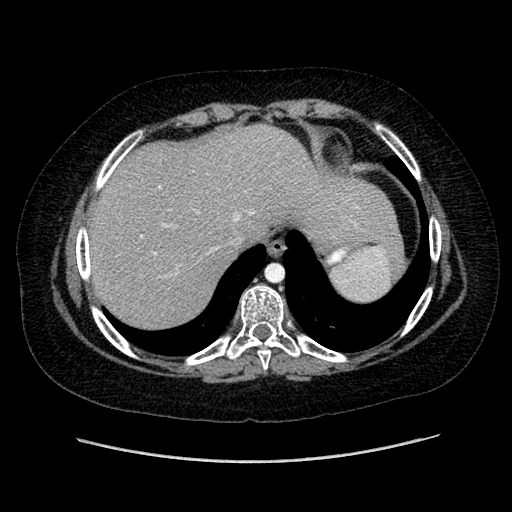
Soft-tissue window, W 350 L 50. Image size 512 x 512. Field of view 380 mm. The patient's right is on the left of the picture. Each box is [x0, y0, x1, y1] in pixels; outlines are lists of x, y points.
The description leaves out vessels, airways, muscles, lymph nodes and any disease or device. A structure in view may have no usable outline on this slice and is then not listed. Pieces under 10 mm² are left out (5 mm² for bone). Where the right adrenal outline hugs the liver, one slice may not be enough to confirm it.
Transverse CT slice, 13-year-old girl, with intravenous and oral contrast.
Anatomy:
Liver: outline 227,124 265,124 279,128 302,145 311,164 323,178 359,178 381,190 391,206 403,246 401,276 394,275 391,254 378,241 356,237 331,249 321,249 302,228 285,226 242,251 219,277 204,309 191,319 162,329 143,329 116,317 98,294 91,261 92,219 104,187 116,169 143,145 153,141 192,140. Right lung at outline 259,245 265,249 263,266 239,295 235,310 223,330 198,351 183,355 152,351 126,338 109,319 109,316 112,316 122,324 144,332 159,332 183,326 196,319 208,307 226,271 246,251. The spinal canal is at [254, 325, 271, 339]. Esophagus at [267, 240, 286, 257]. The left lung is at outline 392,156 404,164 419,189 427,224 427,280 405,320 388,337 357,351 331,349 304,330 288,305 283,259 288,249 286,237 291,232 303,237 332,290 345,302 367,306 385,297 413,263 422,235 416,198 386,164. Stomach at outline 356,242 360,243 359,246 343,259 333,265 325,265 324,259 335,248 343,244. The spleen is at outline 374,247 385,251 391,279 389,287 381,295 369,301 360,302 344,296 337,290 331,279 332,269 354,253 365,248. Skeleton at [76, 230, 90, 278]; outline 93,308 98,310 126,341 127,347 134,356 129,355 117,348 104,335 94,318; outline 137,130 143,131 142,136 132,145 118,162 102,185 98,187 98,177 106,160 126,136; outline 225,338 228,338 228,340 225,350 221,355 218,355 212,359 209,359 198,364 189,364 187,362 188,358 192,355 205,349 217,340 222,340; outline 257,286 271,289 279,296 282,304 280,308 282,318 279,323 281,329 299,350 297,355 292,355 281,347 270,346 264,343 272,332 265,323 260,323 254,328 253,335 261,343 245,348 235,357 229,356 228,350 231,343 238,337 244,327 242,298 249,290; [258, 350, 269, 368]; outline 303,336 311,339 329,350 341,354 345,359 343,361 337,362 329,361 303,351 298,339 298,337; outline 378,124 387,127 411,155 419,171 418,179 387,141 378,134 376,131 376,127; outline 429,288 431,289 431,296 427,306 413,326 402,334 412,311 421,296; [430, 216, 441, 260]. Outer skin contour at outline 305,66 363,72 403,89 439,123 473,171 495,227 499,281 489,326 467,365 450,381 426,393 343,413 274,423 190,421 110,409 81,399 55,383 34,359 24,335 20,308 21,280 16,259 16,239 24,204 48,160 97,109 137,84 190,72.